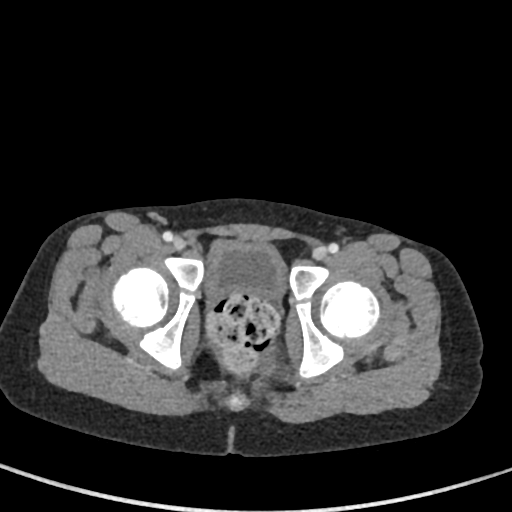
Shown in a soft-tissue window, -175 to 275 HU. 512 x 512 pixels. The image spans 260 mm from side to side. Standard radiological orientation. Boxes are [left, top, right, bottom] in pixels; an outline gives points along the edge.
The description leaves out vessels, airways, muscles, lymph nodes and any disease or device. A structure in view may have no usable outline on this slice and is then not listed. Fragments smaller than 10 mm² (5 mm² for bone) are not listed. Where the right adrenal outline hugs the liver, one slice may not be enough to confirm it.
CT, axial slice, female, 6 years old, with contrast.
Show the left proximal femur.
Outline 343,281 354,281 363,284 375,295 378,302 379,317 376,324 367,333 357,337 348,338 334,335 322,325 320,320 320,308 324,294 334,284.
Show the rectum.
Outline 238,293 249,293 264,299 277,311 281,319 275,340 251,373 243,378 234,376 218,362 205,328 205,315 210,305 225,296.
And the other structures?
Urinary bladder: outline 222,238 268,242 274,245 287,270 288,283 285,291 277,297 266,297 249,290 235,290 208,298 204,289 207,256 212,242
Right proximal femur: outline 140,267 156,272 165,280 168,288 168,297 165,313 158,321 137,327 126,322 117,312 112,302 112,290 117,280 124,273
Other bones: outline 181,292 193,295 194,301 185,319 180,338 179,353 181,362 178,367 173,369 164,365 149,354 140,346 140,342 147,333 162,328 172,319 179,305 179,296; outline 167,258 196,259 202,263 203,275 201,281 193,291 181,287 179,285 177,280 165,264 165,260; outline 296,266 314,266 324,268 328,271 327,277 313,291 308,299 296,299 290,285 290,274 292,268; outline 306,302 310,303 310,316 314,326 328,339 340,346 343,351 343,356 337,363 324,372 310,377 304,377 300,374 304,344 301,323 296,309 297,304
Skin surface: outline 222,198 268,200 352,218 380,226 441,252 453,265 465,287 481,333 482,378 477,397 468,411 444,431 428,437 343,451 257,460 235,456 194,457 108,443 37,421 1,396 1,315 10,305 39,248 52,232 74,218 93,212